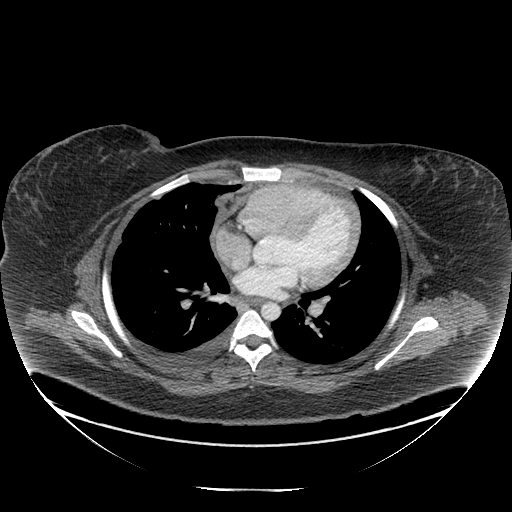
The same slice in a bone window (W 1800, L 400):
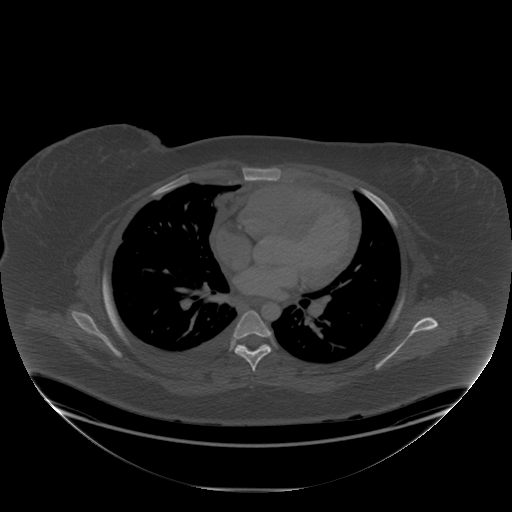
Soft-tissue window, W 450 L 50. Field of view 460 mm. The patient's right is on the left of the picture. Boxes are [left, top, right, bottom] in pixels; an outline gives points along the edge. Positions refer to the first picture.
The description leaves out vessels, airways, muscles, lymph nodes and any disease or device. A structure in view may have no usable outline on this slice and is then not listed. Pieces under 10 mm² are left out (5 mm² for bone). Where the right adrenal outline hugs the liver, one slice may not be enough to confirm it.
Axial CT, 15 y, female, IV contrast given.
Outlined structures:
| Label | Position |
|---|---|
| Spinal canal | [244, 334, 260, 347] |
| Right lung | outline 192,182 233,187 231,191 215,197 216,213 208,236 210,249 229,290 214,293 205,281 197,289 176,287 177,292 187,294 180,300 180,307 187,310 198,298 227,304 236,315 218,334 199,345 182,351 167,351 139,339 121,319 113,295 113,258 123,240 123,232 145,204 with a hole 195,314 193,328 189,330 190,319 |
| Left lung | outline 355,193 365,196 383,214 394,233 400,254 397,295 381,329 365,347 331,363 305,361 289,353 277,341 272,324 285,308 293,305 303,312 304,325 319,338 324,337 322,328 315,321 320,321 319,317 332,296 322,293 322,290 352,261 363,232 361,209 with a hole 347,279 350,280 347,284 341,288 337,286 with a hole 323,319 327,319 331,324 329,326 322,321 |
| Heart | outline 271,182 316,183 340,190 354,200 360,218 358,241 345,268 325,285 284,300 236,290 228,280 210,239 217,216 230,201 253,186 |
| Right breast | outline 117,124 132,126 150,135 178,158 183,167 151,181 120,203 68,256 45,265 25,265 12,260 3,241 3,210 10,183 20,168 36,153 64,138 91,128 |
| Left breast | outline 326,142 427,146 460,154 491,170 502,184 508,209 511,266 507,282 497,288 483,285 460,267 389,191 341,167 311,159 313,152 |
| Bones | outline 73,310 85,313 90,316 96,327 107,337 111,344 121,355 118,356 115,354 100,337 93,333 85,331 79,326 72,316; outline 105,272 107,275 109,290 111,294 111,301 114,307 113,308 115,310 118,324 125,339 123,339 114,328 105,307 103,297 103,278; outline 183,176 187,177 187,181 180,183 156,195 152,194 160,187 177,180; outline 249,310 253,310 271,332 271,338 259,336 255,333 250,333 235,341 237,344 244,345 251,351 257,349 263,344 266,344 271,348 271,351 263,356 256,364 254,371 251,365 242,356 237,354 233,348 230,348 235,328 242,315; [243, 168, 280, 180]; outline 361,188 371,192 386,204 396,221 395,225 361,190; outline 427,316 436,320 438,326 432,330 415,332 406,340 395,354 377,369 375,366 406,338 408,333 412,329 413,325 421,318; outline 403,300 400,311 393,321 392,319 395,312 399,304 |
| Skin surface | outline 112,124 140,128 170,147 222,136 282,136 363,144 394,142 453,152 491,169 501,180 504,197 507,198 505,202 511,225 511,287 496,344 478,378 462,391 443,391 376,415 282,425 204,425 134,413 55,379 32,375 17,348 2,296 0,257 5,194 17,172 41,150 78,132; [64, 412, 73, 418]; [431, 411, 441, 419] |